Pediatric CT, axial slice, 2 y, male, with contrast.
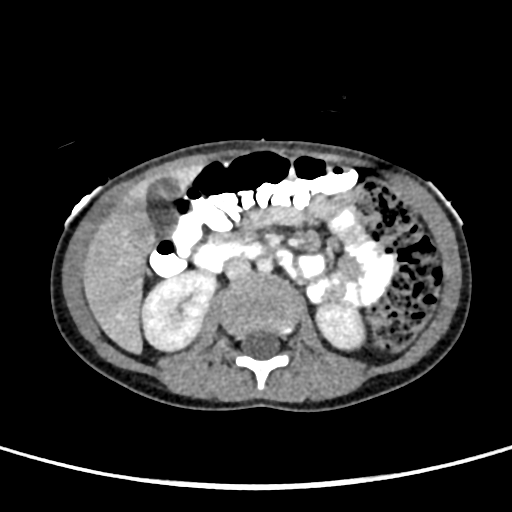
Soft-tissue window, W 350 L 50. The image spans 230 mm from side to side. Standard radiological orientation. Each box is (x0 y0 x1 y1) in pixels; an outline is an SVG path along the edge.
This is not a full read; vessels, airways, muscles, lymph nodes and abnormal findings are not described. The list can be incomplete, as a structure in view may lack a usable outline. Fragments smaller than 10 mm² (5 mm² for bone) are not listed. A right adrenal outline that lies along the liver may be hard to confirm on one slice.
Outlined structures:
[{"structure": "spinal canal", "location": ["(241 333 279 359)"]},
{"structure": "liver", "location": ["outline M194 165L201 167L185 186L176 174L165 173L149 179L143 189V213L154 238L143 261L138 308L141 351L134 353L120 346L104 331L90 307L84 285L86 254L102 222L135 185L154 174Z"]},
{"structure": "gallbladder", "location": ["(144 175 182 234)"]},
{"structure": "duodenum", "location": ["(193 233 266 273)", "(275 247 297 278)"]},
{"structure": "small intestine", "location": ["outline M349 190L354 192V208L364 232L384 255L393 259V270L386 287L376 300L364 307L338 301L315 304L306 295V281L299 276L298 255L322 253L326 270L330 272L344 253L327 245L326 240L332 233L325 223L269 227L258 232L259 239L237 231L243 213L251 208L277 207L299 211L317 195L334 196Z"]},
{"structure": "large intestine", "location": ["outline M255 150L325 158L352 168L360 176L369 175L382 180L414 206L417 220L435 245L442 265V279L433 313L405 348L394 353L382 351L375 346L370 335L366 311L388 287L395 261L367 234L356 210L355 188L336 194L317 193L303 208L249 207L230 229L206 231L183 269L167 277L147 275L146 257L156 239L174 234L180 226L179 214L170 201L180 196L208 163Z"]},
{"structure": "right kidney", "location": ["outline M186 271L212 274L216 279L215 289L195 337L180 349L164 351L147 340L142 324V308L148 294L156 285Z"]},
{"structure": "left kidney", "location": ["(316 303 365 349)"]},
{"structure": "skeleton", "location": ["outline M279 355L287 356L288 362L284 366H278L270 370L265 378L263 387L261 389L258 388V380L255 372L248 367L239 366L236 363V358L239 356H247L254 360L263 361L269 360Z"]},
{"structure": "outer skin contour", "location": ["outline M218 141L299 142L350 148L401 166L438 189L460 219L471 270L467 317L448 352L427 372L398 389L349 407L315 413L261 408L200 411L175 407L127 389L79 357L57 326L50 295L54 253L70 213L92 190L142 162L187 146Z"]}]